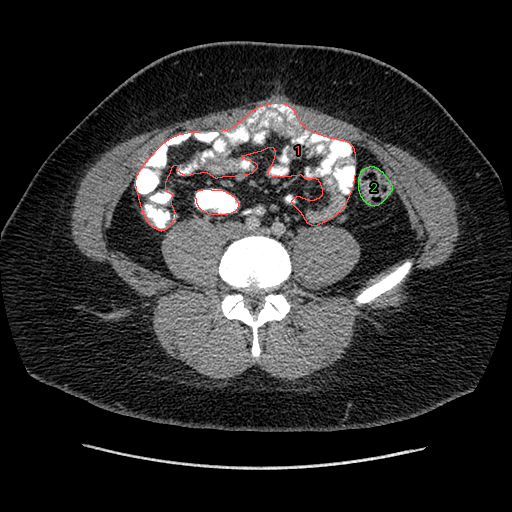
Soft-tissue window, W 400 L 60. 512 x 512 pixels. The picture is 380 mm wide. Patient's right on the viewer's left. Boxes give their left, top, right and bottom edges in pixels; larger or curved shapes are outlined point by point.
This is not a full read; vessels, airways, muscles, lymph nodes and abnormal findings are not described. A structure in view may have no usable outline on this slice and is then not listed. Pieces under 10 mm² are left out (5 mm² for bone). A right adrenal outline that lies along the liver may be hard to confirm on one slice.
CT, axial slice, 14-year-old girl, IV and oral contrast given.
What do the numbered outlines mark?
1: small bowel
2: large bowel
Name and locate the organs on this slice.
[{"structure": "small bowel", "location": ["outline (270, 103) (287, 104) (306, 128) (345, 140) (353, 146) (354, 182) (341, 211) (317, 225) (307, 223) (291, 200) (296, 196) (308, 200) (318, 198) (322, 194) (320, 183) (315, 178) (306, 179) (300, 174) (268, 175) (275, 154) (274, 149) (268, 147) (242, 156) (257, 164) (249, 174) (217, 178) (206, 172) (184, 175) (176, 170) (179, 166) (174, 165) (165, 189) (173, 195) (171, 204) (175, 219) (164, 230) (152, 227) (142, 212) (135, 179) (153, 152) (178, 134) (226, 130) (255, 108)", "left=194, top=189, right=238, bottom=214"]},
{"structure": "large bowel", "location": ["left=358, top=166, right=392, bottom=206"]},
{"structure": "bone", "location": ["outline (250, 236) (263, 236) (272, 239) (286, 251) (291, 270) (287, 278) (279, 284) (261, 288) (258, 282) (252, 281) (245, 287) (236, 287) (229, 284) (220, 275) (220, 262) (229, 246)", "outline (238, 294) (241, 295) (241, 300) (244, 303) (244, 306) (250, 313) (252, 320) (255, 322) (258, 319) (258, 314) (266, 302) (266, 296) (270, 294) (282, 295) (290, 307) (280, 320) (268, 320) (257, 327) (258, 344) (260, 348) (258, 356) (254, 356) (252, 354) (252, 327) (241, 320) (235, 318) (229, 319) (224, 315) (221, 307) (226, 296)", "outline (406, 263) (409, 264) (407, 272) (394, 286) (368, 302) (361, 302) (358, 300) (357, 298) (366, 289) (380, 282) (384, 277) (393, 273) (399, 267)"]},
{"structure": "body surface (skin)", "location": ["outline (232, 40) (329, 46) (380, 60) (427, 90) (490, 163) (499, 180) (510, 219) (510, 293) (491, 354) (469, 392) (418, 417) (378, 427) (342, 431) (223, 431) (166, 425) (106, 411) (46, 385) (30, 373) (14, 338) (1, 293) (2, 227) (51, 152) (120, 84) (172, 52)"]}]